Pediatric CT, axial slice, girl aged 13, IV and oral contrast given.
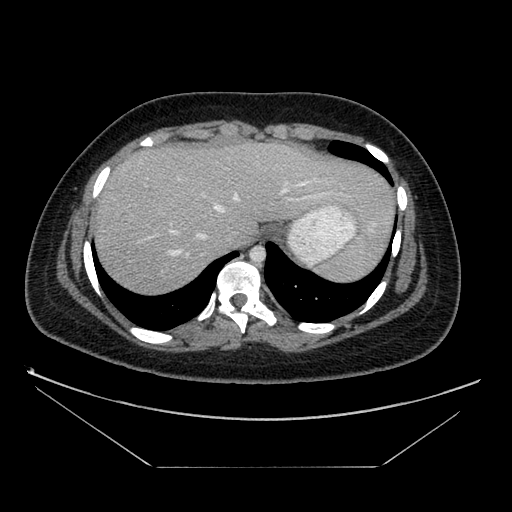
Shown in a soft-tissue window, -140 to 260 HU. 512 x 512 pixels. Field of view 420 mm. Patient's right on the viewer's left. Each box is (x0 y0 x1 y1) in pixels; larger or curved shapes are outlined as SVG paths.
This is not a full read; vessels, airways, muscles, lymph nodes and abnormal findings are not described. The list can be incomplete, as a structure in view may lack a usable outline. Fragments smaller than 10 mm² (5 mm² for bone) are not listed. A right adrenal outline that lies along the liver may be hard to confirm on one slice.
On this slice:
| Structure | Location |
|---|---|
| Liver | outline M244 142L286 146L319 160L355 162L375 170L394 195V217L387 247L371 232L361 230L351 206L340 201H327L307 207L289 219L258 220L256 240L213 259L176 289L148 295L130 291L116 282L102 267L96 254L94 221L100 194L120 163L130 154L147 148L196 150Z |
| Right lung | outline M230 253L234 256L224 263L217 273L215 285L205 306L196 315L168 329H149L130 320L109 299L96 272V264H98L116 284L125 290L139 296H162L188 285L215 260Z |
| Spinal canal | (233 293 246 306) |
| Esophagus | (260 223 283 237) |
| Left lung | outline M269 242L298 267L334 284L357 282L369 275L385 257L388 259L379 282L359 306L329 321H300L280 304L266 282L264 266L266 245Z; outline M334 140L348 142L350 144H354L366 150L387 169L389 177H385L379 171L366 163L356 159L342 157L340 155L333 153L330 150L329 146Z |
| Stomach | outline M323 204H340L347 207L355 219L357 233L330 257L308 267L296 259L287 248L285 243L286 230L296 217Z |
| Spleen | outline M360 234L373 236L383 247V253L379 261L369 272L354 281L336 282L326 279L312 270L337 254Z |
| Skeleton | outline M86 242L89 244L99 293L95 290L92 285L86 271L83 251Z; outline M106 167L109 168L108 176L100 191L94 196L93 187L95 181L101 171Z; (131 328 171 343); (141 138 152 146); outline M213 294L215 295V297L213 300L212 312L207 317L199 319V316L210 303Z; outline M237 261L252 265L257 270L259 275L258 299L272 312L276 319L273 324L269 325L265 320L249 312H245L247 321L244 331L242 332L235 321L220 310L221 302L218 298L220 295L217 283L218 276L228 264Z with a hole M238 292L244 293L247 296V301L242 307V313H232L234 308L228 300L233 294Z; (299 323 333 334); outline M382 282L385 283V287L382 294L372 306L361 313V311L366 306L369 297Z; outline M367 144L383 152L387 157V161H382L374 156L367 148Z; (392 231 400 255); (397 187 407 209) |
| Outer skin contour | outline M185 92L330 94L374 110L411 141L435 177L445 201L461 268L455 317L443 340L430 353L397 369L351 379L288 385H215L166 379L113 365L66 347L36 327L24 296L26 263L38 221L56 185L79 154L117 118L155 98Z |